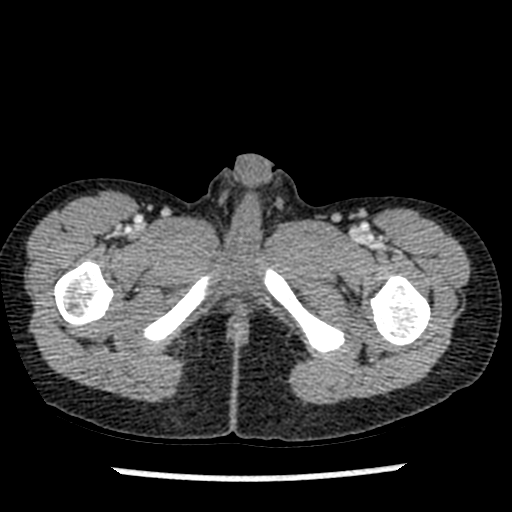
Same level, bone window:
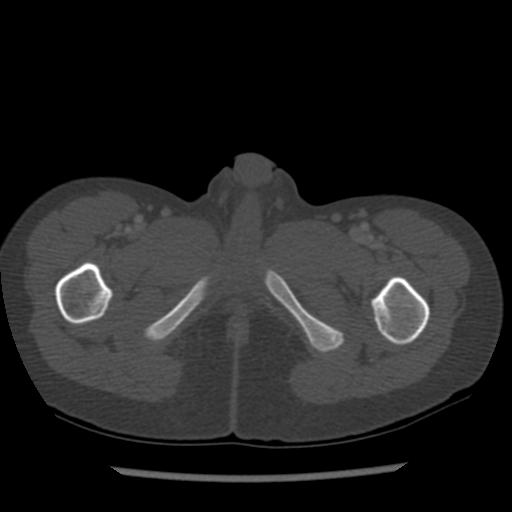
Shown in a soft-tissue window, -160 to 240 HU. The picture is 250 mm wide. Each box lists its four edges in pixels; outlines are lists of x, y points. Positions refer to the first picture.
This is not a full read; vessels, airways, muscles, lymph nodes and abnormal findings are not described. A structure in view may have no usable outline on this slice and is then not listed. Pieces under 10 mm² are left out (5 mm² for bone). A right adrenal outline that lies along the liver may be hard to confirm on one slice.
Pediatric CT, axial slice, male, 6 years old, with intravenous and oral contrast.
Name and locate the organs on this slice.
Right proximal femur at outline (89, 261) (99, 265) (101, 268) (110, 290) (111, 301) (103, 314) (88, 321) (73, 323) (67, 320) (59, 311) (53, 295) (54, 287) (62, 276). Left proximal femur: outline (395, 277) (405, 279) (425, 300) (429, 310) (428, 320) (424, 328) (413, 339) (406, 342) (394, 341) (389, 338) (379, 329) (375, 320) (373, 299) (386, 282). Other bones: outline (203, 277) (207, 278) (207, 283) (203, 289) (203, 298) (200, 302) (181, 323) (164, 338) (159, 340) (153, 340) (149, 338) (145, 334) (145, 329) (150, 324) (165, 315) (190, 290) (196, 282); outline (269, 269) (283, 278) (303, 308) (314, 317) (339, 330) (343, 334) (343, 342) (337, 348) (322, 352) (310, 344) (299, 322) (268, 290) (265, 284) (265, 277). Skin surface at outline (246, 155) (260, 156) (274, 164) (313, 203) (364, 196) (405, 196) (437, 204) (465, 220) (491, 256) (502, 298) (497, 338) (479, 376) (437, 405) (410, 417) (354, 435) (302, 442) (236, 437) (177, 440) (135, 436) (93, 425) (64, 413) (48, 402) (24, 363) (1, 300) (1, 239) (37, 199) (62, 184) (86, 178) (122, 178) (183, 198) (193, 198) (202, 193) (225, 168).